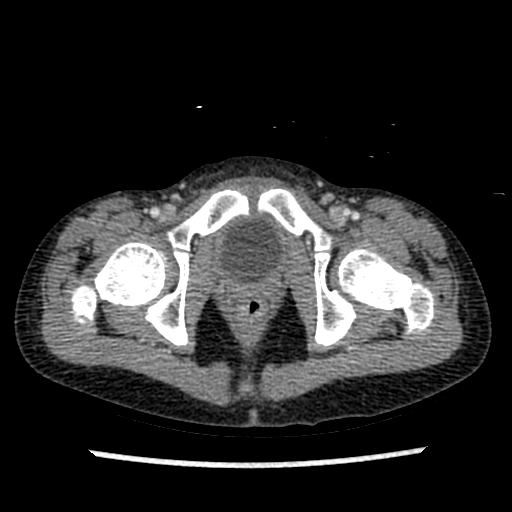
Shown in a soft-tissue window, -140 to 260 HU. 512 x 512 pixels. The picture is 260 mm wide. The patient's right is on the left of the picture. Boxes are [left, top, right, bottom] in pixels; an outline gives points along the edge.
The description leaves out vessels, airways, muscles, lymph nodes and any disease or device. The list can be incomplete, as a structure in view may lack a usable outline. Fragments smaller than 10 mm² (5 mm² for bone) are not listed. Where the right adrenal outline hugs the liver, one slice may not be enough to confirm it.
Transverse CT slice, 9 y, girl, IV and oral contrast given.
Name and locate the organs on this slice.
Right proximal femur: outline 132,242 148,246 161,258 164,282 160,292 142,303 122,304 102,298 96,290 92,320 87,323 74,321 72,316 74,291 83,285 90,285 95,289 96,276 114,252
Urinary bladder: outline 255,214 271,216 281,227 285,241 284,266 275,282 259,288 242,288 225,281 216,272 213,261 214,246 218,232 227,222 239,216
Rectum: [233, 297, 269, 347]
Left proximal femur: outline 358,251 367,251 377,256 430,293 433,316 427,327 417,332 409,331 406,326 407,313 404,307 387,309 371,305 356,298 342,284 339,278 340,264 348,255
Other bones: outline 175,251 185,252 188,255 189,269 183,312 187,343 184,345 176,345 171,342 145,318 150,306 164,296 174,292 178,286 180,267 174,255; outline 224,190 234,190 245,196 248,202 248,212 246,214 240,213 233,216 211,233 202,235 195,232 189,240 188,250 174,247 169,239 168,233 172,233 173,238 177,243 184,244 187,239 188,230 185,227 180,227 180,225 197,212 213,194; outline 271,189 282,189 292,195 305,214 321,230 322,245 327,243 326,237 329,238 329,248 322,251 329,255 325,267 325,284 329,291 335,290 351,304 355,317 346,333 327,346 315,340 318,320 314,279 316,265 314,256 317,252 314,248 316,245 314,235 308,229 296,235 269,211 258,208 260,196
Outer skin contour: outline 243,155 281,158 301,164 337,184 394,192 437,215 467,251 488,303 491,338 478,368 456,385 388,413 282,429 225,429 165,420 72,391 37,373 18,347 14,308 28,262 47,231 70,210 98,196 119,190 164,187 200,166